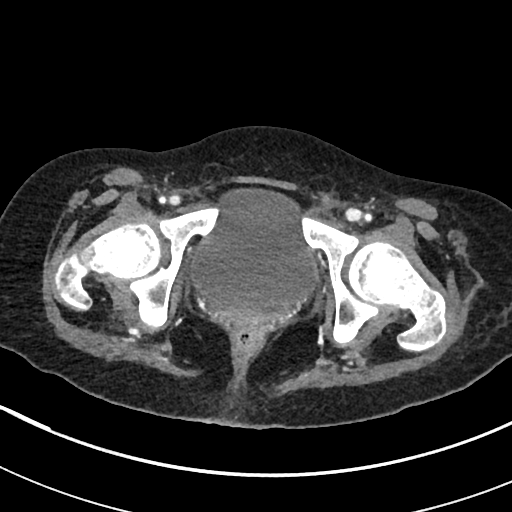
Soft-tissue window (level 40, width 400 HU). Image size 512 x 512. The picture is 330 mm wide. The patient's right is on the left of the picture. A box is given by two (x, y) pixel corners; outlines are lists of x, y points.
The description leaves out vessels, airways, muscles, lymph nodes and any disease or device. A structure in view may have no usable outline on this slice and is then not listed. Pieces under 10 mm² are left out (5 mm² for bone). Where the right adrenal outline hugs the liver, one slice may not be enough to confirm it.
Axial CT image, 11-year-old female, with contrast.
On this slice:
Urinary bladder: outline (238, 189) (264, 190) (290, 199) (298, 208) (303, 243) (315, 266) (315, 283) (309, 294) (274, 314) (248, 309) (226, 310) (209, 305) (192, 279) (194, 254) (201, 241) (215, 228) (222, 199). Rectum: outline (246, 328) (252, 328) (257, 331) (260, 335) (260, 340) (252, 355) (246, 361) (241, 362) (239, 361) (236, 355) (234, 348) (234, 339) (236, 332). Uterus and cervix at outline (218, 311) (258, 312) (273, 318) (273, 320) (269, 323) (259, 325) (227, 326) (217, 319) (216, 314). The right proximal femur is at outline (129, 224) (144, 224) (152, 230) (158, 241) (157, 265) (143, 275) (129, 278) (116, 277) (108, 272) (90, 271) (80, 282) (83, 290) (91, 298) (91, 304) (82, 309) (65, 301) (56, 288) (56, 273) (61, 263) (103, 234). Left femoral head at outline (372, 243) (387, 244) (399, 250) (427, 286) (442, 296) (445, 330) (432, 346) (421, 350) (400, 346) (397, 342) (398, 334) (410, 329) (416, 322) (412, 311) (389, 302) (373, 303) (359, 296) (352, 288) (349, 272) (354, 256). Other bones at outline (210, 208) (217, 210) (213, 227) (205, 235) (193, 234) (183, 249) (179, 267) (169, 291) (165, 321) (159, 326) (149, 325) (140, 317) (139, 299) (130, 285) (136, 280) (156, 274) (161, 268) (166, 269) (171, 263) (172, 242) (162, 232) (160, 222); outline (304, 218) (318, 221) (357, 239) (357, 245) (344, 256) (340, 278) (356, 300) (374, 306) (377, 313) (368, 318) (347, 342) (339, 342) (333, 336) (336, 302) (328, 257) (323, 249) (314, 248) (306, 241) (302, 226). Outer skin contour: outline (244, 126) (274, 126) (304, 132) (390, 172) (469, 188) (510, 205) (510, 359) (457, 393) (386, 417) (307, 429) (242, 429) (169, 419) (114, 405) (1, 349) (0, 215) (32, 174) (51, 160) (78, 150) (131, 148) (157, 152).